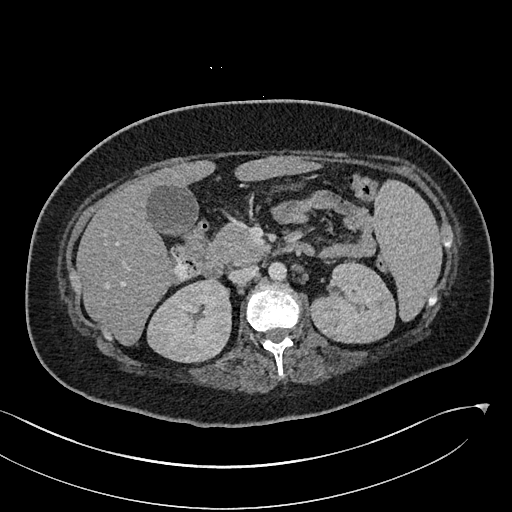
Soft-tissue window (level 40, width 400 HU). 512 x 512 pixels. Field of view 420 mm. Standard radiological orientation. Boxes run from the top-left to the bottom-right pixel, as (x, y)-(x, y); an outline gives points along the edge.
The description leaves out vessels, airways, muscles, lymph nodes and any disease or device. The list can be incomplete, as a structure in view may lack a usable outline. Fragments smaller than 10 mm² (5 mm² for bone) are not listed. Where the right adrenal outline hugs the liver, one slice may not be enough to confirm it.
Axial CT image, boy, 15 years old, contrast given.
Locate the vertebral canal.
Outline (273, 328) (285, 328) (287, 330) (287, 335) (277, 343) (267, 339) (266, 332).
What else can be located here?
Liver: outline (194, 161) (212, 161) (215, 167) (194, 182) (186, 185) (161, 182) (147, 193) (144, 215) (163, 242) (171, 267) (171, 281) (147, 314) (138, 340) (132, 345) (123, 345) (108, 328) (92, 319) (84, 305) (76, 269) (81, 238) (95, 211) (119, 189) (163, 168); outline (273, 156) (291, 156) (302, 158) (311, 162) (317, 162) (321, 164) (321, 166) (312, 170) (276, 175) (253, 181) (241, 180) (236, 177) (235, 171) (240, 164) (250, 160)
Gallbladder: outline (159, 184) (182, 186) (188, 189) (197, 201) (197, 219) (181, 235) (170, 237) (158, 233) (146, 217) (145, 206) (148, 195)
Right kidney: outline (201, 280) (217, 280) (225, 287) (231, 302) (231, 330) (224, 347) (212, 358) (200, 362) (178, 362) (161, 355) (148, 345) (147, 327) (155, 311) (170, 296)
Large bowel: outline (202, 217) (209, 222) (209, 227) (206, 232) (209, 242) (203, 251) (200, 267) (201, 273) (183, 283) (174, 285) (172, 283) (173, 272) (169, 249) (175, 243) (179, 242) (181, 237); outline (357, 170) (363, 172) (368, 176) (376, 178) (379, 182) (378, 190) (373, 202) (368, 206) (361, 205) (355, 199) (348, 183) (348, 178) (350, 174); outline (379, 250) (389, 270) (388, 273) (383, 273) (376, 266) (376, 258)
Duodenum: outline (207, 247) (209, 247) (212, 255) (223, 265) (223, 271) (221, 275) (217, 278) (208, 278) (202, 273) (203, 258); (276, 243)-(294, 254)
Pancreas: outline (228, 223) (233, 223) (244, 228) (257, 244) (268, 244) (271, 247) (267, 255) (261, 260) (244, 267) (230, 268) (225, 265) (213, 254) (210, 244) (219, 231)
Stomach: outline (295, 180) (306, 180) (307, 185) (301, 191) (285, 190) (272, 194) (268, 193) (270, 187) (274, 184)
Small bowel: outline (313, 190) (330, 191) (371, 213) (373, 237) (376, 243) (373, 255) (351, 258) (317, 258) (295, 251) (294, 242) (298, 240) (310, 244) (316, 254) (330, 244) (357, 243) (361, 239) (360, 231) (355, 233) (344, 226) (342, 214) (328, 208) (311, 209) (307, 214) (308, 219) (304, 223) (281, 224) (273, 218) (270, 212) (271, 206) (284, 200) (305, 199)
Left kidney: outline (344, 262) (355, 262) (373, 270) (383, 280) (393, 298) (394, 324) (390, 332) (380, 339) (365, 343) (336, 341) (321, 332) (312, 320) (310, 307) (315, 299) (326, 294) (338, 297) (344, 294) (332, 277) (334, 268)
Spleen: outline (388, 179) (404, 183) (423, 199) (433, 214) (441, 242) (441, 265) (435, 283) (420, 310) (409, 321) (404, 321) (399, 315) (396, 281) (375, 233) (375, 200) (382, 184)
Bone: outline (269, 288) (279, 290) (285, 295) (289, 295) (297, 305) (297, 319) (291, 327) (282, 327) (278, 325) (259, 331) (249, 322) (247, 308) (250, 298) (254, 294) (265, 291); outline (286, 337) (291, 340) (292, 344) (290, 346) (286, 346) (281, 353) (282, 374) (280, 375) (278, 373) (278, 366) (274, 354) (271, 351) (267, 350) (263, 346) (263, 343) (266, 340) (269, 340) (275, 344) (278, 344); (430, 298)-(434, 303)
Body surface (skin): outline (272, 99) (326, 102) (373, 114) (424, 140) (458, 172) (481, 211) (493, 258) (491, 311) (475, 347) (451, 365) (341, 409) (247, 427) (200, 427) (158, 419) (93, 401) (57, 381) (40, 362) (32, 346) (25, 305) (26, 269) (32, 234) (40, 212) (57, 184) (98, 143) (149, 116) (196, 104)